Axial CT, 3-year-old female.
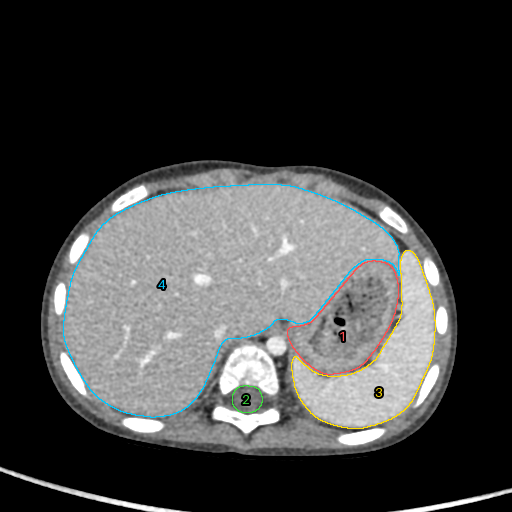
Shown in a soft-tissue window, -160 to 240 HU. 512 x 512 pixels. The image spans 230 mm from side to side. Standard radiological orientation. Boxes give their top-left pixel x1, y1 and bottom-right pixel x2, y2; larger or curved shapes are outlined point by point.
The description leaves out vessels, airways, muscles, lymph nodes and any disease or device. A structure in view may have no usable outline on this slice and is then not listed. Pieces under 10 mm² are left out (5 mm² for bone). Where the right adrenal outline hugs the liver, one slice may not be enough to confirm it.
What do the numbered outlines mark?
1: stomach
2: vertebral canal
3: spleen
4: liver
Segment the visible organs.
The liver is at outline [248, 184, 302, 188, 335, 200, 372, 220, 397, 245, 399, 275, 388, 261, 366, 259, 348, 273, 309, 321, 295, 323, 277, 319, 254, 335, 226, 339, 218, 350, 203, 388, 181, 411, 150, 417, 126, 413, 108, 405, 89, 389, 81, 377, 63, 336, 70, 281, 94, 234, 116, 213, 161, 194]. Vertebral canal: outline [243, 385, 254, 386, 258, 388, 261, 393, 262, 402, 259, 408, 255, 411, 241, 412, 238, 411, 232, 404, 232, 394, 234, 390, 237, 387]. The stomach is at outline [372, 260, 389, 264, 397, 278, 398, 298, 392, 321, 375, 350, 359, 367, 340, 373, 322, 373, 295, 351, 287, 329, 310, 322, 353, 271]. Spleen at outline [405, 250, 412, 251, 419, 261, 434, 309, 433, 351, 421, 383, 409, 405, 381, 423, 347, 428, 322, 421, 310, 413, 298, 397, 292, 377, 292, 359, 296, 356, 313, 371, 328, 376, 353, 373, 374, 360, 400, 317, 400, 260]. Bone: x1=54 y1=285 x2=65 y2=312; x1=61 y1=354 x2=84 y2=392; x1=70 y1=236 x2=87 y2=261; x1=113 y1=187 x2=146 y2=210; x1=125 y1=418 x2=161 y2=431; outline [219, 407, 246, 415, 260, 414, 269, 410, 273, 410, 276, 412, 277, 418, 270, 423, 260, 424, 249, 431, 244, 431, 231, 422, 218, 419, 214, 415, 214, 412]; outline [245, 346, 253, 346, 260, 349, 271, 361, 277, 383, 276, 389, 272, 393, 252, 384, 239, 384, 227, 392, 224, 392, 221, 389, 220, 380, 229, 358, 237, 349]; x1=340 y1=429 x2=381 y2=445; x1=381 y1=208 x2=405 y2=231; x1=418 y1=366 x2=438 y2=401; x1=424 y1=261 x2=438 y2=284; x1=436 y1=308 x2=447 y2=332. The body surface (skin) is at outline [198, 160, 268, 166, 307, 165, 336, 170, 383, 191, 421, 227, 436, 249, 449, 278, 455, 301, 457, 337, 445, 391, 419, 428, 390, 446, 351, 458, 265, 460, 231, 454, 196, 455, 148, 447, 114, 436, 84, 419, 64, 400, 48, 370, 41, 338, 44, 289, 60, 247, 84, 214, 121, 184, 156, 168].